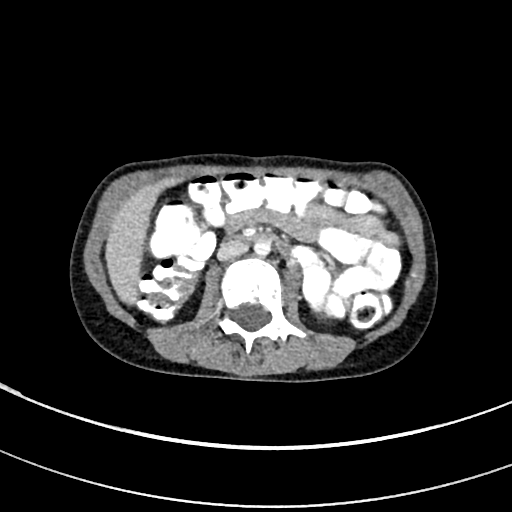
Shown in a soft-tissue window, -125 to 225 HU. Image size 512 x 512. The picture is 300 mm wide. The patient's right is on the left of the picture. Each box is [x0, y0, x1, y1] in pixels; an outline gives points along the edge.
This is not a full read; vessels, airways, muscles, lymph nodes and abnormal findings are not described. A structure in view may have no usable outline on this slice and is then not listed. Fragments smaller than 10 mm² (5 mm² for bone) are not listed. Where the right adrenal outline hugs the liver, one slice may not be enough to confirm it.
Axial CT, girl, 9 years old, with contrast.
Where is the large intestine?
Outline 231,171 336,180 374,195 385,204 387,212 383,215 374,211 351,214 325,201 314,200 308,205 304,218 266,207 251,207 230,214 219,229 217,243 196,287 170,320 158,323 136,309 146,244 156,208 166,195 195,176; [348, 290, 393, 330]; 52.3 cm².
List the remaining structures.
Liver: outline 173,175 181,175 184,179 164,188 153,202 145,229 135,302 131,305 126,304 116,293 108,273 106,241 110,227 122,205 135,191 158,179; 13.5 cm²
Duodenum: outline 262,232 273,233 286,242 291,249 290,253 287,256 284,256 280,252 275,243 268,238 259,238 251,245 247,245 243,241 239,240 229,240 223,242 222,241 222,238 228,234 241,234 245,236 250,236; 2.1 cm²
Small intestine: outline 315,201 351,216 373,212 401,240 401,269 393,285 387,291 363,288 353,292 345,318 334,324 317,321 306,303 301,288 303,269 291,255 293,245 298,242 295,238 268,223 255,223 233,232 223,230 231,215 255,208 304,220 309,206; 35.4 cm²
Bones: outline 248,259 263,260 276,271 281,289 283,316 305,334 303,337 292,333 289,333 285,339 279,335 274,340 268,336 259,336 253,340 247,352 245,339 240,334 237,332 227,334 223,330 220,322 226,318 248,332 257,331 272,319 271,312 262,304 256,305 247,301 229,307 225,303 222,283 227,269 235,262
Skin surface: outline 211,152 249,156 294,154 375,161 391,166 410,183 431,223 438,283 431,319 406,356 381,371 358,377 300,383 245,381 143,369 118,359 95,342 76,311 69,276 74,236 93,191 109,173 130,162